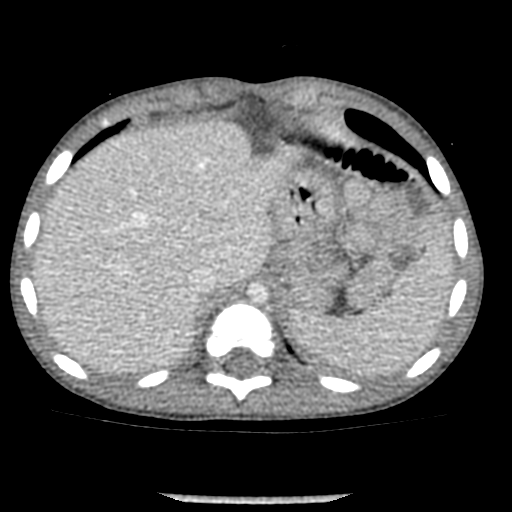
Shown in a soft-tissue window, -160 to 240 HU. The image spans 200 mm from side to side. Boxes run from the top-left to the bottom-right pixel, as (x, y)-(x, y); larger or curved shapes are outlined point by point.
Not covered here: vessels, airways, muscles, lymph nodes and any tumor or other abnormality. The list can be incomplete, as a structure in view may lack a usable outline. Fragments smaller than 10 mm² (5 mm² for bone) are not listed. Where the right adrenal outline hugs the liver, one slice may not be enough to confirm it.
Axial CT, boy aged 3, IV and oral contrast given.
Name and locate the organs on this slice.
- Liver: outline (206, 120) (229, 120) (240, 124) (251, 140) (253, 155) (287, 150) (304, 157) (284, 175) (269, 205) (270, 251) (254, 273) (201, 301) (196, 310) (191, 350) (179, 365) (130, 377) (90, 371) (58, 347) (40, 311) (32, 263) (48, 201) (70, 167) (113, 136) (139, 126); 71.6 cm²
- Right lung: outline (117, 126) (120, 127) (115, 132) (100, 140) (86, 151) (81, 152) (83, 148) (100, 133) (105, 130) (115, 128)
- Spinal canal: (223, 346)-(258, 378)
- Small intestine: outline (271, 116) (304, 119) (373, 146) (409, 168) (423, 186) (431, 213) (417, 257) (386, 293) (361, 309) (351, 308) (343, 293) (351, 262) (338, 241) (340, 173) (323, 159) (272, 141) (265, 129) (265, 123); 20.9 cm²
- Stomach: outline (299, 166) (324, 171) (337, 189) (334, 235) (337, 248) (345, 256) (347, 264) (339, 290) (326, 309) (302, 303) (270, 264) (275, 244) (272, 205) (288, 174); 12.6 cm²
- Spleen: outline (435, 214) (445, 218) (450, 231) (453, 272) (443, 321) (419, 356) (394, 375) (367, 378) (324, 363) (295, 340) (287, 325) (293, 304) (329, 316) (345, 316) (359, 313) (389, 294) (422, 254); 18.2 cm²
- Left lung: outline (349, 110) (356, 110) (358, 112) (368, 114) (388, 126) (418, 154) (425, 165) (426, 174) (424, 174) (416, 166) (398, 153) (355, 131) (346, 120) (346, 113); 2.4 cm²
- Bones: (21, 278)-(36, 314); (24, 212)-(39, 246); (46, 151)-(71, 183); (54, 354)-(86, 378); (138, 370)-(167, 386); outline (239, 303) (252, 306) (267, 319) (271, 328) (269, 340) (273, 343) (270, 355) (258, 355) (249, 347) (243, 345) (234, 346) (219, 356) (211, 355) (208, 351) (206, 344) (208, 338) (213, 333) (212, 326) (217, 317) (224, 309); outline (211, 373) (221, 373) (225, 376) (233, 377) (240, 381) (256, 376) (266, 376) (270, 379) (270, 382) (265, 386) (251, 389) (244, 397) (239, 399) (229, 388) (220, 385) (215, 385) (209, 382) (207, 380) (207, 376); (321, 377)-(358, 392); (407, 348)-(439, 377); (427, 157)-(449, 194); (449, 280)-(466, 316); (453, 219)-(467, 257)
- Skin surface: outline (292, 76) (338, 80) (391, 102) (421, 127) (453, 172) (467, 202) (483, 262) (479, 309) (458, 354) (434, 381) (406, 401) (375, 413) (340, 419) (253, 423) (162, 421) (111, 411) (63, 387) (44, 370) (24, 341) (12, 308) (9, 284) (11, 254) (20, 213) (30, 186) (49, 153) (92, 110) (134, 90) (197, 77) (266, 81)